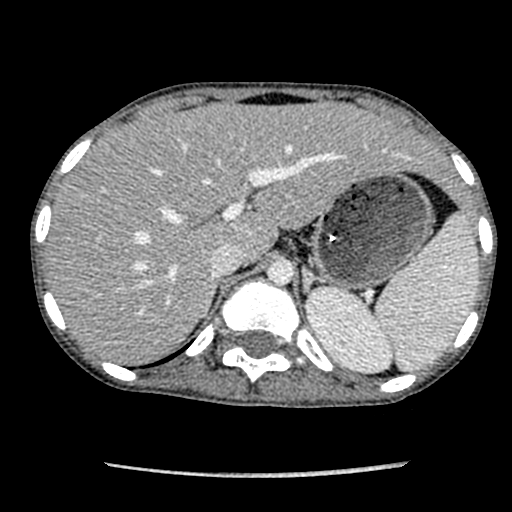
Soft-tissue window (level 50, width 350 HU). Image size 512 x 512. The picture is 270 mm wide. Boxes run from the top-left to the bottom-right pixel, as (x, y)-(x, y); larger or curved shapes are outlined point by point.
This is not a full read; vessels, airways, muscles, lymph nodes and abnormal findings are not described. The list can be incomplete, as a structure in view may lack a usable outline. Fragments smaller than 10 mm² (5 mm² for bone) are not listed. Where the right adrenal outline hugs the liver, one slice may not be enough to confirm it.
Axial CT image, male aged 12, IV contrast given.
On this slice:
[{"structure": "spinal canal", "location": ["(242, 330)-(273, 357)"]},
{"structure": "liver", "location": ["outline (328, 100) (361, 106) (432, 140) (470, 191) (477, 225) (472, 224) (463, 209) (440, 187) (418, 173) (391, 169) (365, 171) (336, 190) (313, 220) (299, 227) (280, 229) (276, 242) (263, 255) (214, 279) (191, 331) (160, 357) (139, 364) (118, 363) (89, 352) (75, 339) (46, 279) (43, 258) (58, 190) (94, 143) (127, 124) (205, 104) (286, 105)"], "area": "about 163.5 cm² on this slice"},
{"structure": "spleen", "location": ["outline (457, 210) (469, 223) (477, 247) (479, 267) (473, 300) (448, 347) (429, 365) (415, 371) (402, 371) (396, 367) (393, 345) (375, 315) (376, 302) (389, 281) (427, 245)"], "area": "about 28.3 cm² on this slice"},
{"structure": "stomach", "location": ["outline (379, 172) (405, 176) (422, 189) (431, 206) (429, 231) (412, 258) (385, 279) (362, 287) (336, 285) (322, 276) (314, 262) (312, 241) (317, 222) (329, 201) (343, 186)"], "area": "about 29.1 cm² on this slice"},
{"structure": "right adrenal gland", "location": ["outline (214, 285) (216, 287) (209, 311) (206, 316) (202, 317) (211, 289)"]},
{"structure": "left adrenal gland", "location": ["(301, 265)-(325, 293)"]},
{"structure": "left kidney", "location": ["outline (320, 286) (348, 290) (367, 306) (389, 342) (393, 355) (389, 366) (378, 372) (361, 373) (341, 366) (329, 356) (310, 327) (305, 313) (309, 294)"], "area": "about 14.5 cm² on this slice"},
{"structure": "skeleton", "location": ["(35, 206)-(50, 241)", "outline (47, 293) (51, 294) (61, 314) (65, 326) (62, 329) (55, 324) (47, 312) (44, 303) (44, 296)", "outline (87, 140) (89, 141) (87, 149) (78, 161) (68, 171) (63, 172) (61, 170) (61, 167) (67, 155) (77, 145)", "(103, 363)-(135, 380)", "outline (209, 325) (211, 325) (213, 329) (213, 335) (210, 342) (200, 352) (194, 355) (187, 354) (186, 351) (189, 347) (200, 333)", "outline (253, 282) (260, 282) (281, 290) (291, 299) (298, 322) (289, 341) (283, 336) (263, 328) (238, 330) (231, 328) (226, 323) (223, 314) (224, 305) (243, 286)", "outline (235, 347) (241, 348) (249, 357) (254, 359) (264, 358) (272, 353) (282, 355) (289, 362) (289, 366) (284, 370) (266, 370) (254, 380) (252, 380) (240, 366) (226, 365) (223, 362) (224, 354)", "outline (301, 330) (305, 330) (313, 338) (331, 364) (331, 369) (324, 370) (318, 367) (299, 347) (297, 344) (297, 339) (298, 333)", "(381, 375)-(415, 392)", "(453, 155)-(473, 184)", "outline (472, 312) (474, 312) (477, 315) (475, 327) (468, 338) (457, 347) (454, 345) (457, 335) (468, 316)", "(478, 217)-(492, 252)"]},
{"structure": "outer skin contour", "location": ["outline (241, 81) (353, 84) (382, 90) (418, 110) (475, 168) (491, 209) (497, 236) (490, 298) (480, 331) (470, 349) (451, 370) (424, 390) (388, 405) (329, 408) (245, 407) (132, 392) (112, 387) (82, 369) (64, 352) (47, 328) (34, 289) (30, 226) (40, 193) (64, 152) (86, 131) (145, 94) (188, 82)"]}]